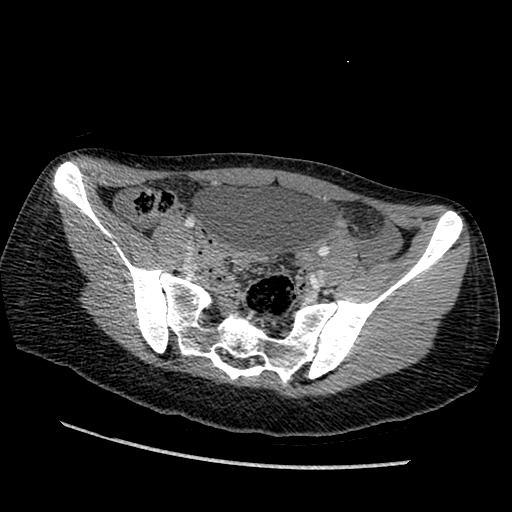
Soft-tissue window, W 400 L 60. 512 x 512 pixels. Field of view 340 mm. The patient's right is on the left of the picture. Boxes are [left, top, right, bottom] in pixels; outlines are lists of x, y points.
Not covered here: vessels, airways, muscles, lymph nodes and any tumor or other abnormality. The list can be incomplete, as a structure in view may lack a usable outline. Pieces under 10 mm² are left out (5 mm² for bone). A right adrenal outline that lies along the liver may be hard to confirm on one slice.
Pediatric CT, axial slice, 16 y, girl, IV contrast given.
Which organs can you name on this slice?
Small intestine, large intestine and urinary bladder.
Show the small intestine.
Outline 198,220 217,237 235,248 273,256 269,261 250,265 237,276 242,286 239,304 233,312 224,317 220,314 215,297 197,284 194,277 194,240; outline 340,212 343,215 349,234 345,237 330,240 317,248 315,253 320,262 309,273 309,290 305,299 299,305 297,301 297,283 294,276 298,270 295,258 296,254 298,251 307,247 314,246 322,241 334,228 338,218 338,214; about 21.0 cm² on this slice.
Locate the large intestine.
At [111, 185, 182, 230]; [242, 271, 296, 324]; about 19.9 cm² on this slice.
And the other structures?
- Urinary bladder: outline 215,185 246,189 278,187 328,201 337,209 336,220 326,235 303,247 285,251 258,251 242,247 216,233 193,207 196,193; about 32.1 cm² on this slice
- Skeleton: outline 66,162 71,162 79,170 88,203 94,215 100,224 110,234 110,236 107,235 89,216 81,211 78,206 63,194 58,192 56,189 54,185 55,174 58,168; outline 447,211 454,212 461,219 462,227 441,257 396,288 374,308 348,353 333,369 310,378 312,358 302,363 285,382 270,369 232,379 209,357 182,353 179,337 169,325 165,349 157,352 139,328 131,285 133,279 113,243 134,267 159,269 184,280 188,277 190,282 201,287 210,298 197,317 204,328 217,328 232,315 246,320 268,338 284,340 294,327 296,313 303,307 346,299 367,303 387,291 418,262 437,223 with a hole 219,347 240,357 258,354 263,364 253,368 233,368 219,358 216,353
- Outer skin contour: outline 88,147 148,156 249,152 311,160 387,186 433,194 456,202 471,215 479,228 499,304 497,338 479,379 468,392 443,407 405,421 332,437 269,437 229,433 156,413 101,389 64,367 24,351 14,338 1,296 1,248 29,191 46,166 66,152